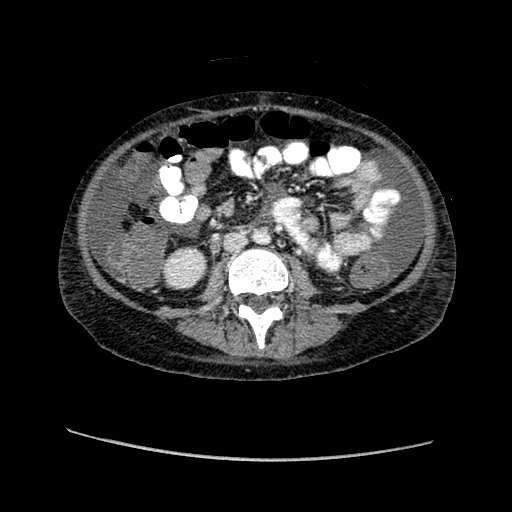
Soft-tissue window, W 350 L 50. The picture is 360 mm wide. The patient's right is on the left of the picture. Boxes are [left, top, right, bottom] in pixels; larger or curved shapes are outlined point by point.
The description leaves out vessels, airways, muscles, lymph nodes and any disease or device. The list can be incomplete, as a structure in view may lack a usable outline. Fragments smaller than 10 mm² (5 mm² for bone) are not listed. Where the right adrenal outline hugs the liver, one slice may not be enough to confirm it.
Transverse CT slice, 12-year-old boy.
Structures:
The small intestine is at outline 201,119 214,120 228,141 211,163 212,169 205,180 206,191 201,202 215,208 232,196 235,204 229,216 211,215 201,224 197,236 188,237 172,232 162,222 154,206 152,183 158,167 158,143 162,135 179,124; outline 305,140 323,140 357,148 365,160 377,162 385,184 399,190 401,195 380,241 363,253 345,258 337,273 320,269 280,223 262,219 261,210 272,190 304,199 307,211 319,220 320,235 330,240 329,211 344,212 348,209 349,196 345,190 335,189 327,177 305,175 299,164 276,164 259,178 240,177 230,167 228,151 232,145 240,145 254,153 266,144. Large intestine: outline 146,216 154,218 166,234 167,243 156,281 152,285 139,288 127,282 115,269 106,255 106,248 117,233 130,230 141,218; outline 145,138 150,140 155,146 154,158 142,170 137,182 134,185 127,185 120,179 120,171 124,162 134,147; [220, 109, 312, 141]; [350, 253, 390, 289]. Right kidney: [163, 246, 206, 289]. Bones at [228, 249, 288, 294]; outline 241,305 252,309 259,318 267,309 271,307 277,307 282,313 281,317 272,320 266,329 263,339 264,346 262,348 259,347 256,335 249,320 239,315 239,308. Skin surface: outline 252,90 319,96 342,104 387,126 424,163 445,202 455,243 455,281 451,298 441,321 428,335 401,349 340,371 293,379 241,381 171,373 129,361 100,346 69,313 60,294 58,256 70,203 90,165 122,133 163,108 207,96.